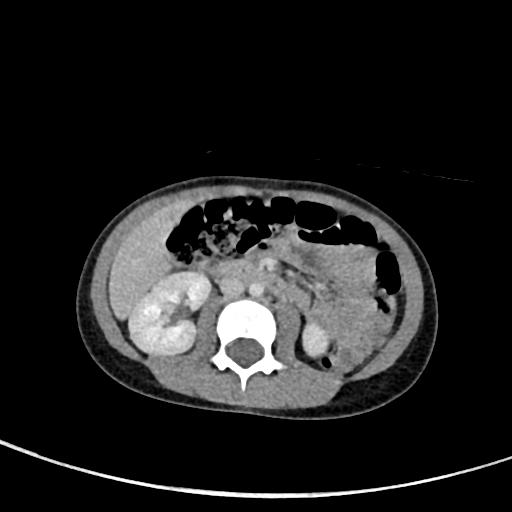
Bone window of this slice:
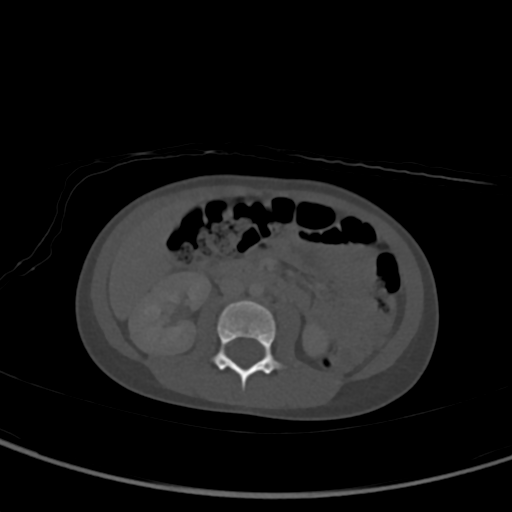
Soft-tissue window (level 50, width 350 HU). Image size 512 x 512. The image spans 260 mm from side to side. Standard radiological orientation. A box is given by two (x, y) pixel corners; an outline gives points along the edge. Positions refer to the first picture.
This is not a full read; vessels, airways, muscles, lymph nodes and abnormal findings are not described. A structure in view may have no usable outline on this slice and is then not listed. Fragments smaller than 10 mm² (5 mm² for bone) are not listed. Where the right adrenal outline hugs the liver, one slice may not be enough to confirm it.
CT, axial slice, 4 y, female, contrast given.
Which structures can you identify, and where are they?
- Liver: outline (182, 201) (193, 201) (194, 204) (178, 218) (162, 242) (170, 269) (146, 290) (129, 310) (125, 319) (119, 318) (109, 299) (111, 269) (119, 248) (142, 221) (162, 208)
- Duodenum: outline (232, 260) (245, 260) (260, 271) (279, 276) (285, 283) (285, 288) (279, 295) (276, 295) (267, 290) (265, 285) (260, 281) (244, 283) (235, 276) (221, 276) (216, 278) (212, 276) (210, 273) (210, 269) (212, 267) (222, 262)
- Small bowel: outline (286, 226) (296, 226) (296, 237) (305, 243) (372, 248) (376, 251) (372, 266) (374, 282) (382, 292) (397, 299) (395, 320) (383, 347) (375, 356) (349, 371) (337, 367) (329, 357) (330, 336) (326, 329) (317, 321) (308, 321) (284, 293) (287, 285) (292, 284) (307, 293) (315, 305) (326, 306) (338, 298) (338, 280) (332, 275) (306, 273) (290, 262) (272, 256) (263, 257) (258, 267) (246, 258) (258, 244) (279, 236)
- Large bowel: outline (236, 194) (296, 196) (363, 218) (396, 255) (401, 288) (391, 295) (378, 286) (375, 277) (378, 252) (374, 247) (307, 242) (298, 237) (299, 227) (295, 224) (284, 225) (279, 234) (258, 242) (244, 256) (189, 268) (173, 265) (164, 242) (183, 215) (199, 202); (318, 355)-(343, 374)
- Right kidney: outline (180, 271) (201, 272) (211, 284) (206, 299) (198, 308) (193, 311) (180, 302) (164, 324) (172, 326) (179, 320) (191, 320) (196, 328) (194, 341) (188, 349) (179, 353) (148, 354) (138, 348) (130, 338) (128, 317) (136, 304) (159, 280)
- Left kidney: (302, 322)-(328, 359)
- Bone: outline (241, 300) (255, 302) (270, 312) (275, 325) (275, 335) (270, 345) (270, 353) (281, 365) (281, 367) (274, 368) (267, 374) (261, 370) (252, 373) (247, 377) (243, 389) (240, 376) (235, 371) (228, 366) (221, 370) (212, 359) (222, 346) (217, 331) (220, 315) (229, 304) with a hole (239, 336) (255, 338) (265, 350) (265, 355) (247, 369) (241, 368) (232, 361) (223, 349) (225, 344)
- Body surface (skin): outline (212, 175) (307, 180) (336, 186) (368, 201) (410, 235) (433, 277) (437, 331) (427, 364) (405, 392) (380, 407) (357, 415) (332, 419) (284, 419) (200, 409) (154, 399) (120, 384) (99, 367) (84, 345) (76, 316) (78, 282) (92, 245) (112, 218) (138, 198) (168, 184)